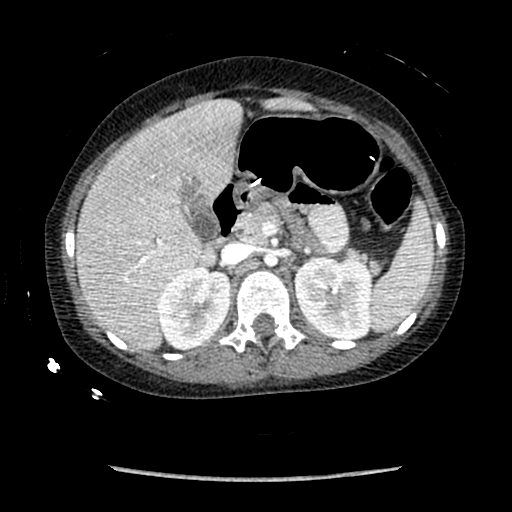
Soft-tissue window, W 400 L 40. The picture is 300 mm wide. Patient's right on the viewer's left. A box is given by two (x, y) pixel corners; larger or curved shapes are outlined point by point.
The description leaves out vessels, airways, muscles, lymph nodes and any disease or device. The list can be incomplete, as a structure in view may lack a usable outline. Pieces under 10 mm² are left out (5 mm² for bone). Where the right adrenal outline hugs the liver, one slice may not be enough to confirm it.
Axial CT image, girl, 6 years old, with intravenous and oral contrast.
On this slice:
The liver is at outline (220, 99) (234, 100) (241, 109) (233, 143) (231, 175) (210, 195) (205, 194) (194, 181) (184, 183) (178, 190) (183, 220) (209, 252) (209, 258) (201, 265) (176, 273) (159, 291) (155, 300) (159, 347) (131, 345) (95, 316) (82, 294) (76, 265) (76, 234) (82, 204) (100, 170) (126, 142) (169, 116); outline (275, 98) (291, 98) (300, 100) (311, 105) (315, 109) (312, 111) (270, 110) (266, 109) (263, 106) (262, 103) (265, 100); area 82.2 cm². The right kidney is at outline (197, 267) (205, 268) (208, 272) (221, 272) (227, 277) (228, 308) (221, 324) (208, 338) (193, 348) (180, 350) (168, 343) (162, 334) (158, 318) (158, 299) (173, 278); area 15.8 cm². Gallbladder at outline (189, 184) (196, 186) (200, 190) (215, 220) (216, 233) (212, 238) (208, 240) (201, 239) (193, 231) (184, 215) (182, 209) (181, 191) (184, 186); area 4.5 cm². The duodenum is at outline (229, 182) (232, 182) (234, 184) (234, 198) (244, 207) (244, 211) (239, 216) (227, 242) (216, 250) (211, 250) (208, 247) (208, 244) (218, 238) (219, 227) (210, 205) (218, 192); area 4.5 cm². Pancreas at outline (263, 204) (272, 205) (277, 210) (280, 217) (280, 223) (278, 224) (270, 222) (265, 223) (261, 226) (261, 230) (266, 236) (268, 243) (266, 245) (250, 244) (238, 239) (235, 231) (238, 221) (242, 215) (247, 211); outline (349, 248) (366, 254) (373, 261) (376, 262) (381, 269) (379, 273) (375, 275) (373, 274) (367, 264) (355, 257) (345, 258) (344, 255); area 5.4 cm². Stomach at outline (273, 114) (340, 115) (368, 127) (382, 149) (379, 166) (370, 183) (360, 191) (338, 194) (324, 191) (305, 180) (297, 180) (286, 194) (279, 194) (255, 206) (242, 204) (236, 197) (239, 140) (252, 121); area 36.1 cm². Vertebral canal: outline (262, 314) (270, 316) (273, 320) (273, 330) (267, 335) (261, 335) (257, 333) (253, 327) (253, 323) (256, 317). Left kidney: outline (314, 258) (329, 258) (337, 263) (354, 260) (368, 270) (368, 329) (360, 337) (337, 338) (326, 335) (302, 312) (296, 296) (295, 278) (300, 267); area 17.6 cm². The large bowel is at outline (388, 155) (407, 168) (414, 184) (413, 200) (408, 212) (400, 222) (389, 230) (385, 229) (378, 222) (369, 202) (369, 189) (380, 165); area 8.4 cm². Spleen: outline (417, 198) (425, 205) (432, 231) (433, 264) (429, 282) (418, 303) (401, 322) (387, 331) (374, 333) (370, 328) (371, 290) (390, 268) (412, 221); area 15.9 cm². The bone is at (66, 232)-(74, 255); (108, 332)-(125, 348); (164, 354)-(181, 359); outline (256, 272) (268, 272) (274, 275) (286, 290) (289, 323) (303, 336) (290, 349) (286, 348) (284, 339) (279, 337) (275, 331) (278, 326) (278, 319) (264, 310) (251, 316) (250, 327) (254, 332) (254, 340) (248, 339) (242, 351) (238, 351) (231, 344) (220, 342) (221, 339) (227, 337) (236, 329) (238, 325) (238, 293) (245, 279); (332, 339)-(354, 349); (398, 314)-(415, 333); (436, 224)-(445, 247). Body surface (skin): outline (250, 55) (286, 58) (334, 70) (376, 90) (405, 116) (437, 168) (463, 221) (465, 255) (459, 294) (446, 325) (431, 346) (401, 370) (375, 381) (337, 389) (219, 399) (180, 399) (143, 393) (100, 374) (78, 357) (65, 341) (54, 315) (46, 280) (46, 218) (82, 147) (99, 123) (125, 98) (180, 70) (222, 58).